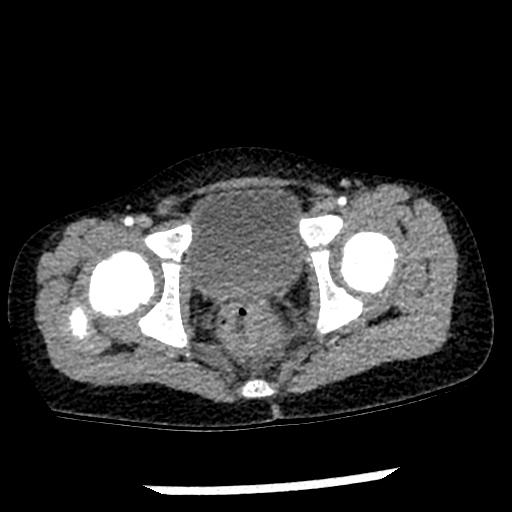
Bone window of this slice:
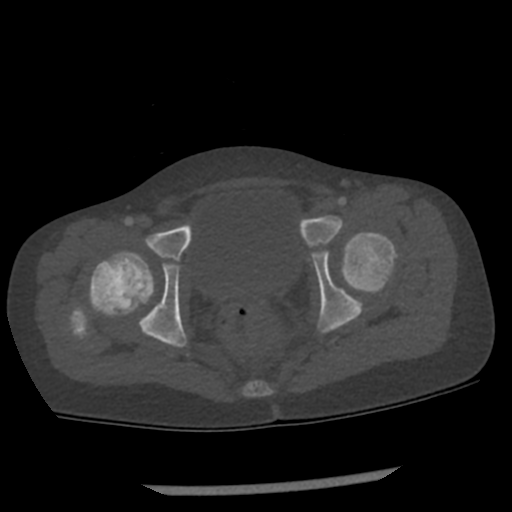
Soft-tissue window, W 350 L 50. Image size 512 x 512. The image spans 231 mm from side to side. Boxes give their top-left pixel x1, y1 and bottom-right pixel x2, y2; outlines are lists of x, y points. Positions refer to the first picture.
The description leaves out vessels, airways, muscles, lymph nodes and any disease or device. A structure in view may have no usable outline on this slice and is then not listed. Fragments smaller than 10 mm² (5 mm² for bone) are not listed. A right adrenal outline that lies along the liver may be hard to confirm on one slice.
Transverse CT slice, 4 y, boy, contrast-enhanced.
Structures:
Head of the right femur at x1=69 y1=308 x2=86 y2=338; outline [119, 251, 132, 252, 145, 262, 152, 275, 153, 294, 146, 304, 138, 304, 128, 313, 102, 315, 92, 307, 90, 302, 92, 274, 100, 262]. Bladder: outline [254, 190, 276, 190, 294, 200, 302, 253, 300, 272, 292, 283, 270, 293, 231, 297, 206, 295, 190, 277, 196, 208, 211, 196]. Rectum at outline [250, 301, 260, 301, 269, 305, 277, 314, 282, 326, 283, 336, 279, 344, 271, 352, 261, 356, 246, 356, 234, 352, 225, 344, 218, 331, 217, 319, 224, 306]. The head of the left femur is at outline [361, 232, 381, 234, 391, 242, 395, 250, 395, 259, 389, 279, 376, 292, 355, 289, 343, 276, 342, 256, 344, 247, 353, 236]. Remaining bones at outline [163, 263, 173, 263, 179, 266, 178, 292, 180, 317, 183, 331, 186, 335, 186, 343, 181, 347, 167, 344, 146, 335, 138, 323, 162, 298, 165, 282, 162, 269]; x1=145 y1=224 x2=191 y2=261; x1=243 y1=381 x2=272 y2=396; x1=299 y1=216 x2=342 y2=247; outline [323, 250, 329, 253, 328, 269, 333, 283, 362, 304, 361, 312, 354, 319, 323, 333, 318, 327, 320, 294, 311, 256, 312, 252, 320, 252]. Body surface (skin) at outline [231, 147, 284, 150, 349, 170, 420, 182, 448, 197, 460, 210, 473, 234, 491, 299, 493, 338, 480, 368, 455, 385, 398, 403, 244, 429, 172, 428, 73, 415, 52, 406, 24, 362, 7, 311, 12, 269, 24, 244, 47, 224, 120, 196, 176, 162, 203, 152].